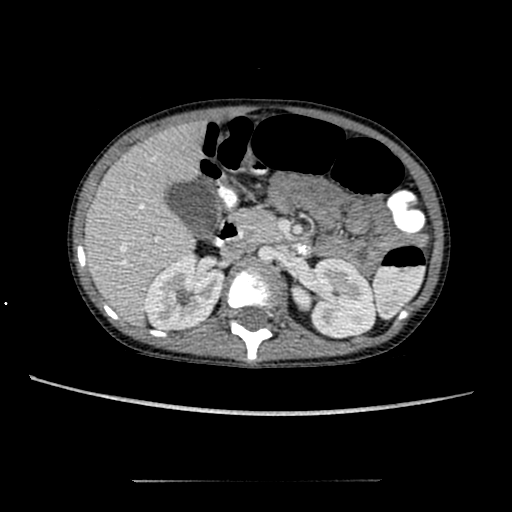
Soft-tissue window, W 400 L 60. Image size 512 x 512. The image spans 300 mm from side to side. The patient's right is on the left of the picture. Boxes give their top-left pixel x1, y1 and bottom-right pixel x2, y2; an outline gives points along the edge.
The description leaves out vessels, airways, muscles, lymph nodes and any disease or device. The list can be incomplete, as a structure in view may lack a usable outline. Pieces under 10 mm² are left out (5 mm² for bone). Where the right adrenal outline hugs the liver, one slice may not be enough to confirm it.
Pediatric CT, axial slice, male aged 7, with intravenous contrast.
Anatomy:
Liver at outline [202, 119, 207, 121, 197, 160, 197, 176, 167, 184, 162, 194, 163, 204, 194, 238, 195, 246, 151, 277, 142, 297, 145, 324, 136, 326, 115, 311, 91, 276, 85, 245, 88, 208, 103, 177, 126, 152, 157, 132]. The right kidney is at outline [191, 254, 195, 255, 197, 271, 223, 272, 224, 278, 218, 299, 208, 316, 191, 327, 175, 330, 157, 329, 146, 316, 146, 292, 159, 273]. The gallbladder is at outline [189, 181, 203, 182, 216, 194, 219, 200, 219, 222, 215, 230, 206, 237, 196, 236, 169, 209, 165, 202, 165, 194, 169, 186]. Large intestine at outline [279, 113, 318, 118, 379, 140, 404, 163, 406, 175, 403, 182, 387, 196, 361, 196, 324, 176, 273, 169, 254, 174, 226, 171, 228, 179, 240, 190, 241, 201, 236, 207, 224, 210, 217, 192, 199, 177, 200, 155, 208, 123]; outline [409, 244, 418, 245, 423, 249, 426, 258, 425, 273, 416, 293, 393, 316, 384, 319, 380, 317, 376, 305, 373, 291, 374, 276, 383, 258, 390, 251]. The duodenum is at outline [239, 209, 241, 209, 241, 227, 250, 236, 274, 240, 278, 242, 297, 241, 311, 243, 311, 256, 304, 257, 288, 245, 277, 242, 247, 245, 224, 245, 222, 247, 215, 245, 212, 242, 212, 238, 218, 231, 222, 222, 227, 216]. The spinal canal is at outline [249, 306, 259, 306, 265, 310, 267, 314, 267, 321, 262, 327, 250, 330, 239, 321, 237, 317, 238, 312, 242, 308]. Pancreas: outline [258, 209, 269, 211, 276, 217, 277, 226, 281, 230, 283, 235, 282, 237, 260, 236, 246, 231, 243, 222, 244, 215, 249, 211]. Small intestine at outline [274, 172, 322, 178, 361, 199, 386, 199, 400, 189, 410, 190, 416, 195, 418, 207, 425, 218, 428, 242, 424, 247, 414, 241, 388, 249, 369, 278, 343, 257, 315, 257, 316, 221, 302, 210, 278, 212, 268, 201, 267, 183]. Left kidney at outline [327, 258, 337, 258, 351, 264, 369, 284, 375, 319, 366, 332, 339, 338, 328, 337, 313, 324, 313, 311, 303, 311, 297, 306, 292, 295, 292, 285, 306, 282, 313, 275, 316, 265]. Bones: x1=78 y1=246 x2=85 y2=265; x1=104 y1=305 x2=117 y2=319; x1=150 y1=330 x2=165 y2=336; outline [243, 271, 249, 274, 255, 274, 259, 276, 257, 279, 261, 281, 266, 287, 265, 290, 268, 293, 268, 295, 264, 301, 264, 305, 260, 305, 258, 303, 248, 304, 235, 308, 228, 303, 228, 294, 230, 287, 236, 276]; outline [232, 322, 235, 322, 251, 332, 265, 328, 271, 333, 269, 337, 263, 339, 259, 343, 256, 349, 256, 356, 254, 359, 248, 358, 248, 350, 246, 347, 246, 343, 243, 339, 232, 332]. The skin surface is at outline [219, 98, 310, 102, 357, 114, 390, 132, 430, 171, 441, 193, 449, 223, 447, 273, 427, 315, 396, 347, 356, 363, 315, 367, 247, 368, 191, 363, 144, 355, 124, 346, 89, 310, 74, 281, 67, 250, 70, 207, 84, 173, 113, 138, 139, 120, 180, 104].